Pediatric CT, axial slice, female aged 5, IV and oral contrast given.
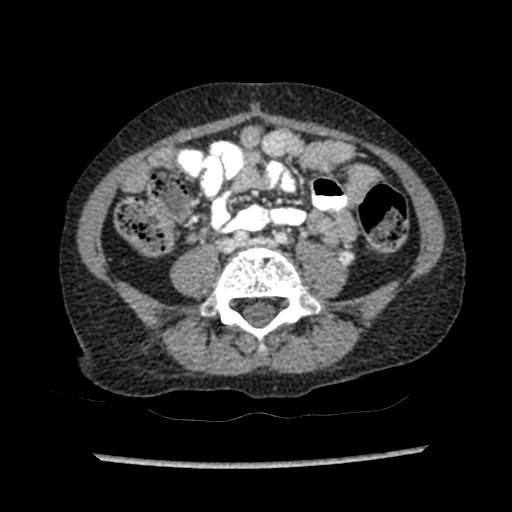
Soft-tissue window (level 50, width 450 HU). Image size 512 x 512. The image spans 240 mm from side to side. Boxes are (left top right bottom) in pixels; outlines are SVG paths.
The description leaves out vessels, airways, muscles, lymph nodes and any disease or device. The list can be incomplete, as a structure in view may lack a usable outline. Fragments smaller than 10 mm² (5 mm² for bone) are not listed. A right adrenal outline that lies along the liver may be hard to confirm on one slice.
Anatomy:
Small intestine: outline M248 125L281 130L309 139L347 143L362 162L382 172V176L369 184L353 205L355 236L348 245L330 247L299 225L265 231H215L198 188L180 170L156 169L141 188L125 184L127 176L156 150L171 146H202Z; 38.6 cm². Large intestine at outline M159 172H169L186 185L192 196V206L189 214L177 226L172 247L163 255L151 256L135 249L120 235L114 215L122 201L143 196L150 177Z; outline M375 183H386L400 189L405 197L408 209V226L405 237L398 248L389 255H383L369 245L360 230L356 216V206L362 193L368 186Z; 16.2 cm². The bones are at outline M255 247L267 248L283 256L297 273L300 285L320 306L313 315L300 317L294 322L284 321L260 338L235 322L224 323L218 311L212 316L200 313V306L216 287L226 266L240 252Z with a hole M263 295L284 296L287 298V307L262 329L253 328L227 305L233 297Z. Skin surface: outline M215 82H297L332 90L379 115L432 164L457 204L466 256L459 312L434 348L397 367L296 397L279 399H261L231 391H182L130 397L104 390L84 375L64 307L58 269L59 241L70 192L100 150L138 114L176 92Z.